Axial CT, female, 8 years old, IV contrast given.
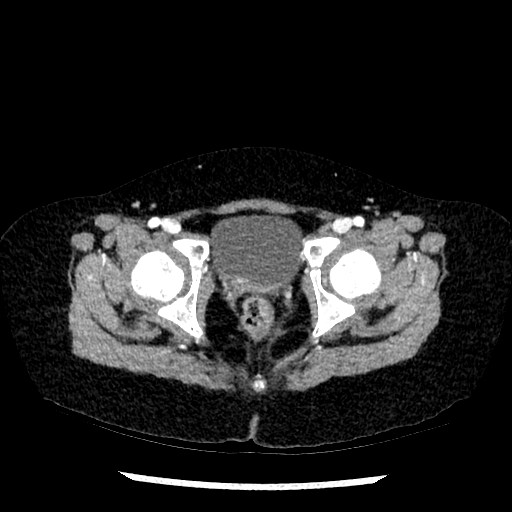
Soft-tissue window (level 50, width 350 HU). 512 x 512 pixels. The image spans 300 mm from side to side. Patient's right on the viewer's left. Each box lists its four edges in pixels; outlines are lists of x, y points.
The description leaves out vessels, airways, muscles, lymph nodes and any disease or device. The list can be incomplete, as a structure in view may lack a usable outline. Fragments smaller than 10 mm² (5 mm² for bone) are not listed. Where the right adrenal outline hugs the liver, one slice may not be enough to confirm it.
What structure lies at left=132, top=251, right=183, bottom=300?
Right proximal femur.
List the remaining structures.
Urinary bladder: outline (237, 215) (276, 215) (291, 219) (299, 226) (302, 236) (300, 262) (290, 280) (277, 286) (257, 285) (242, 277) (224, 276) (216, 269) (211, 252) (211, 228) (218, 220)
Uterus and cervix: outline (234, 278) (243, 279) (250, 284) (256, 286) (267, 288) (277, 287) (280, 289) (279, 293) (267, 294) (238, 291) (228, 283) (229, 279)
Rectum: left=241, top=295, right=273, bottom=334
Left proximal femur: left=329, top=248, right=381, bottom=299
Other bones: outline (181, 239) (202, 240) (206, 242) (208, 246) (208, 254) (200, 268) (201, 276) (195, 302) (195, 315) (201, 329) (201, 334) (198, 337) (195, 337) (176, 323) (158, 313) (170, 299) (175, 296) (177, 298) (183, 297) (190, 289) (192, 267) (189, 259) (174, 246) (174, 243); outline (328, 237) (336, 238) (338, 243) (326, 255) (318, 267) (320, 272) (320, 283) (328, 293) (350, 304) (354, 311) (325, 332) (320, 335) (315, 335) (314, 330) (318, 319) (318, 306) (310, 277) (313, 268) (304, 255) (303, 250) (304, 245) (309, 240)
Outer skin contour: outline (246, 146) (273, 146) (315, 154) (420, 196) (481, 204) (510, 223) (510, 297) (485, 367) (465, 397) (432, 419) (410, 427) (335, 445) (269, 449) (251, 443) (205, 445) (144, 435) (80, 415) (43, 395) (22, 358) (1, 297) (1, 233) (20, 216) (43, 204) (106, 192) (178, 160)